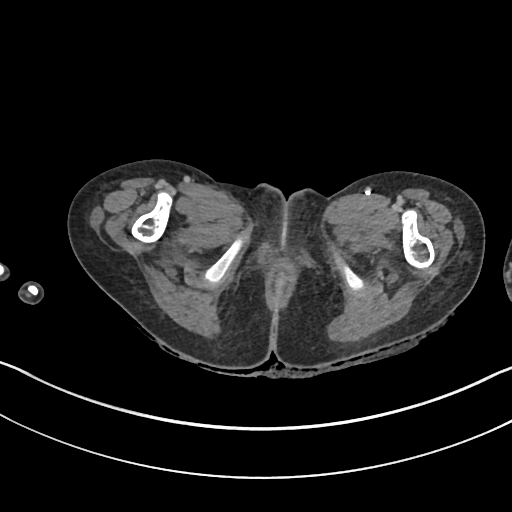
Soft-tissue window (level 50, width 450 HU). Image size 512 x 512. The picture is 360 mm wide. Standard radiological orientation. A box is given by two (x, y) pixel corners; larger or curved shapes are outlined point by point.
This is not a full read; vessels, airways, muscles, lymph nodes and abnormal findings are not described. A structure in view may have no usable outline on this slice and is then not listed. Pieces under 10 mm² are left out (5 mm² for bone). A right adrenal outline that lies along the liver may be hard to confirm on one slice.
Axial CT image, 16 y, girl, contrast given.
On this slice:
The rectum is at (276, 259)-(289, 271). Right proximal femur at outline (160, 192) (165, 192) (172, 199) (169, 215) (163, 233) (154, 242) (147, 243) (140, 241) (131, 233) (132, 226) (139, 217) (153, 210) (157, 203) (157, 196); 5.9 cm². The left proximal femur is at outline (409, 210) (413, 210) (416, 213) (417, 231) (422, 236) (427, 237) (433, 246) (434, 259) (432, 263) (425, 268) (418, 268) (411, 265) (404, 256) (402, 243) (402, 215); 6.3 cm². Other bones: outline (238, 240) (240, 241) (239, 248) (221, 277) (216, 281) (211, 281) (208, 279) (206, 277) (207, 271); outline (346, 268) (348, 268) (361, 281) (362, 285) (360, 287) (353, 288) (349, 284) (345, 272). Skin surface at outline (142, 160) (180, 162) (220, 182) (238, 186) (270, 185) (280, 190) (286, 200) (292, 193) (304, 189) (332, 194) (357, 180) (383, 172) (433, 176) (461, 189) (477, 206) (485, 232) (481, 268) (473, 287) (452, 315) (436, 326) (414, 337) (400, 339) (377, 353) (307, 370) (290, 368) (272, 351) (267, 360) (250, 368) (223, 371) (208, 363) (183, 357) (156, 343) (94, 282) (70, 243) (68, 214) (79, 190) (107, 170).